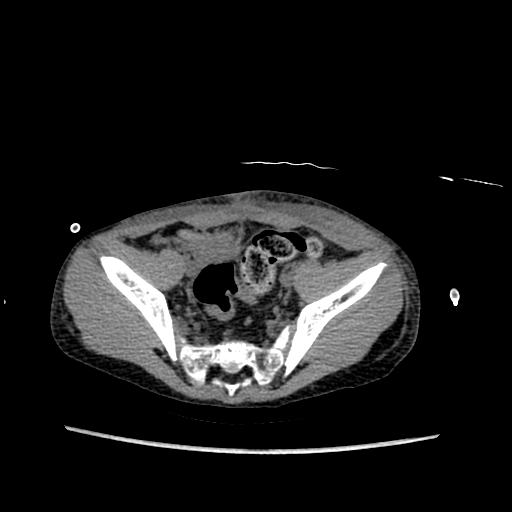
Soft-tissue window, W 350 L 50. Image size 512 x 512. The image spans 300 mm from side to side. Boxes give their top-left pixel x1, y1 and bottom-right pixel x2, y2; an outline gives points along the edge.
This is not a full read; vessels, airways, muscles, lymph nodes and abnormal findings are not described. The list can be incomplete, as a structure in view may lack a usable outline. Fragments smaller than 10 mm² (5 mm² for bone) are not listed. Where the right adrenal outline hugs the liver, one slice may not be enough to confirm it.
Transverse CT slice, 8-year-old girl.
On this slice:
| Label | Position |
|---|---|
| Small intestine | outline [222, 228, 231, 232, 239, 239, 240, 248, 235, 254, 220, 259, 199, 261, 195, 259, 180, 242, 159, 244, 152, 240, 152, 235, 155, 233, 161, 235, 173, 235, 182, 229, 209, 232] |
| Large intestine | outline [263, 227, 318, 236, 324, 246, 323, 255, 318, 258, 303, 254, 291, 257, 279, 266, 272, 288, 259, 301, 249, 305, 237, 300, 234, 316, 226, 321, 210, 317, 192, 295, 192, 280, 206, 264, 234, 259, 248, 239] |
| Bones | outline [103, 256, 114, 257, 122, 261, 163, 295, 171, 318, 176, 356, 174, 360, 143, 314, 110, 281, 102, 265, 101, 258]; outline [285, 328, 288, 331, 287, 340, 282, 348, 277, 348, 283, 360, 271, 376, 271, 380, 265, 384, 259, 382, 255, 377, 254, 368, 247, 363, 237, 371, 230, 372, 220, 362, 212, 361, 205, 370, 202, 380, 196, 379, 189, 373, 180, 356, 184, 346, 202, 347, 243, 343, 247, 346, 270, 350, 275, 346]; x1=226 y1=384 x2=238 y2=394; outline [379, 263, 385, 265, 369, 290, 325, 324, 302, 357, 287, 374, 285, 362, 292, 346, 301, 311, 307, 305, 339, 290, 362, 272] |
| Skin surface | outline [248, 190, 291, 192, 332, 204, 380, 230, 409, 257, 421, 294, 419, 326, 407, 354, 386, 375, 358, 387, 278, 407, 229, 409, 193, 405, 157, 395, 85, 365, 58, 346, 50, 327, 52, 294, 62, 264, 82, 234, 146, 210] |